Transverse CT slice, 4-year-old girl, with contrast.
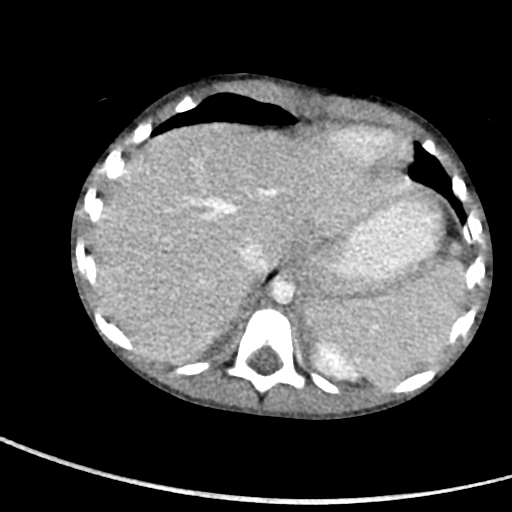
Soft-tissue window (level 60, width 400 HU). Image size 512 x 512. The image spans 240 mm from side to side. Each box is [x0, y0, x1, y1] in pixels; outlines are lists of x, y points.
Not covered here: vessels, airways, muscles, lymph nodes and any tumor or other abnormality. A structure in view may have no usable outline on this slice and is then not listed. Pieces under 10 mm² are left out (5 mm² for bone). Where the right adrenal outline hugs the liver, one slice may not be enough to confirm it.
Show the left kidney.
Outline 315,335 328,338 346,350 355,362 360,378 358,380 351,381 339,380 319,372 313,365 310,355 311,343.
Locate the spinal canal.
Outline 263,347 271,348 276,352 278,357 277,368 274,371 266,374 262,374 255,371 251,364 253,354 258,349.
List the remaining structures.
- Liver: outline 205,125 271,132 354,172 400,177 413,182 418,188 390,197 342,231 304,247 285,263 263,271 219,336 197,356 174,362 153,357 139,349 108,316 98,286 96,240 108,194 134,155 170,132
- Right lung: outline 217,94 232,94 247,98 259,104 275,106 289,115 290,118 286,121 267,121 265,123 212,119 209,121 175,125 163,130 159,129 170,119 197,108 205,100
- Heart: outline 328,121 361,122 392,128 409,141 411,145 409,158 393,173 370,174 342,165 301,143 299,134 304,127
- Spleen: outline 441,256 455,258 463,267 465,285 461,308 439,354 391,385 372,383 343,345 314,331 306,322 302,311 302,302 306,298 372,297 401,284
- Stomach: outline 408,192 431,195 443,212 443,241 422,267 382,291 345,296 325,293 306,278 302,265 310,254 330,247 373,210
- Left adrenal gland: [302, 321, 309, 342]
- Left lung: outline 417,147 422,149 430,156 432,156 438,162 449,181 449,186 455,200 456,206 454,206 444,194 433,187 415,179 411,175 411,168 414,164 417,163
- Skeleton: outline 80,241 83,243 84,255 86,257 90,256 95,264 96,284 92,284 86,275 82,273 78,268 76,258 76,247; [84, 188, 102, 221]; outline 98,309 99,309 99,313 101,317 108,324 114,325 119,330 129,341 131,344 131,346 133,348 132,349 128,349 119,345 111,340 102,332 96,321 96,313 99,310; [99, 149, 124, 178]; [132, 123, 151, 142]; [176, 97, 195, 111]; [176, 362, 208, 374]; outline 269,308 278,311 289,322 292,364 294,371 303,378 301,387 279,381 261,391 249,379 233,375 228,371 236,365 240,341 251,317 258,310 with a hole 265,343 278,353 284,364 281,369 268,376 257,374 245,363 246,358; [312, 374, 338, 393]; outline 430,370 433,371 433,376 419,387 409,391 397,392 393,390 397,385 409,377; [423, 140, 437, 154]; [449, 309, 475, 342]; [453, 176, 466, 200]; outline 472,212 481,225 481,231 479,236 482,241 480,242 475,240 472,243 467,244 460,231 460,227 465,224; [465, 257, 484, 288]
- Outer skin contour: outline 220,73 264,74 386,98 432,124 461,160 489,225 493,249 491,292 483,319 466,350 440,379 419,395 374,413 327,420 215,409 176,397 146,381 124,365 96,332 78,296 70,263 70,227 82,184 108,144 139,113 188,82